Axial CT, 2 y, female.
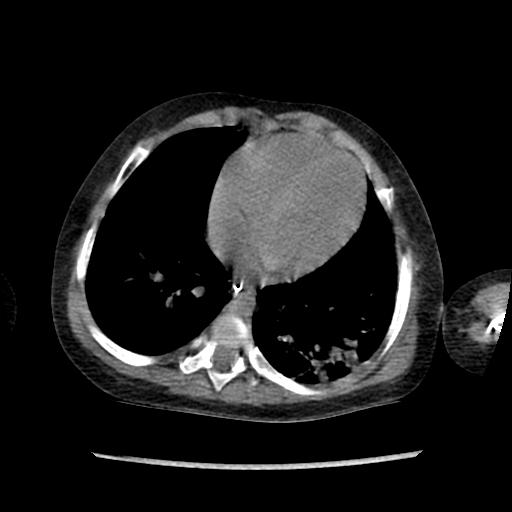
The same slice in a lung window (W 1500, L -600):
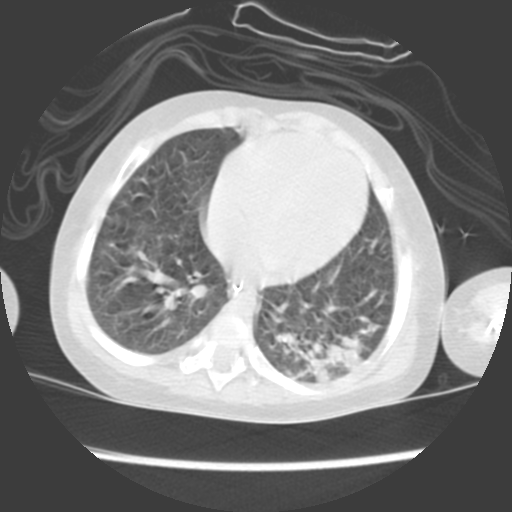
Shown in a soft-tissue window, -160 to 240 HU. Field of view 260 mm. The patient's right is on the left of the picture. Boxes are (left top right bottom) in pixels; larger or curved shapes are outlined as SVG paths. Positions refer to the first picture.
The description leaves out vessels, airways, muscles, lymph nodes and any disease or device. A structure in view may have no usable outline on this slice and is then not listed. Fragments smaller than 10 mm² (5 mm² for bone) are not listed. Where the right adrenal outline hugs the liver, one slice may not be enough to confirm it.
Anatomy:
| Structure | Location |
|---|---|
| Right lung | outline M225 126L243 133L245 138L225 157L219 168L207 203L202 233L207 247L228 275L229 299L195 336L178 347L157 354L128 349L102 330L86 295L90 257L108 206L133 172L164 141L188 130Z with a hole M156 270L167 278L164 282H153L147 276L149 271Z with a hole M195 285L206 288L199 298L189 292Z with a hole M178 288L183 291L174 297V307L166 308L165 298Z |
| Heart | outline M276 131L310 134L348 150L363 166L367 195L357 229L332 256L300 277L264 284L233 273L220 260L206 238L204 219L223 161L251 138Z |
| Vertebral canal | outline M222 345L231 347L234 353V357L231 364L224 369H220L214 363L212 358L215 350Z |
| Esophagus | (231 278 248 296) |
| Left lung | outline M369 184L391 222L394 236L396 290L389 325L381 343L368 358L361 360L352 349L336 355L347 369L343 375L332 378L319 369L316 382L297 381L273 367L254 341L252 316L257 291L267 285L296 280L321 266L344 246L360 225Z |
| Bone | outline M90 230H92L94 236L93 243L91 245V251L89 254V259L85 264L83 275L81 277H78V260L86 236Z; outline M93 329H95L117 346L134 354L148 358L150 362L144 365H133L121 360L107 350L95 338L93 335Z; outline M138 148L146 150V155L138 163H136L132 170L126 176L125 180L114 191L113 186L124 164Z; outline M213 342L215 343V345L213 352L209 358V361L211 363L210 367L208 368L201 366L189 372H184L182 370L180 365L187 358H193L208 343Z; (194 338 202 345); outline M239 358L242 359L244 368L228 379L221 387V389H216L209 372L212 371L217 374H230L233 370L232 368Z; (235 319 246 337); outline M250 347L253 349L257 348L260 353V357L269 369L273 370L275 373L280 374L313 393H297L271 380L264 374L258 372L252 365L249 358Z; (249 378 257 387); (377 189 393 209); outline M404 258L408 262L407 267L410 272V289L407 307L403 321L395 338L391 344L386 348L391 336L389 332L396 309L401 263Z; (486 312 504 338) |
| Body surface (skin) | outline M202 92H229L331 106L355 116L379 134L397 155L419 193L435 235L446 280L458 285L487 272H510V302L485 364L472 371L445 355H439L418 385L395 402L328 418L294 422L246 421L133 405L111 397L83 375L58 339L51 307L54 253L68 208L95 162L133 120L168 100Z |